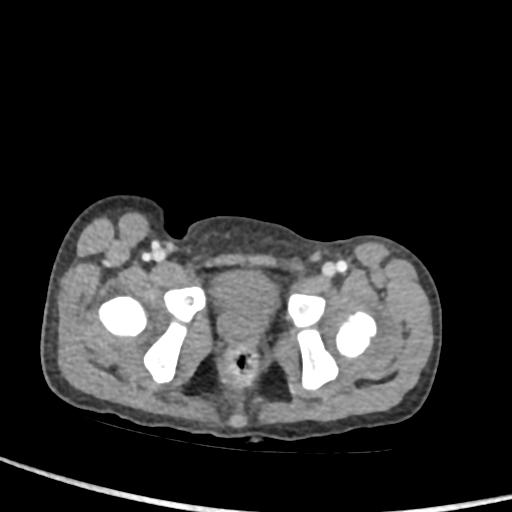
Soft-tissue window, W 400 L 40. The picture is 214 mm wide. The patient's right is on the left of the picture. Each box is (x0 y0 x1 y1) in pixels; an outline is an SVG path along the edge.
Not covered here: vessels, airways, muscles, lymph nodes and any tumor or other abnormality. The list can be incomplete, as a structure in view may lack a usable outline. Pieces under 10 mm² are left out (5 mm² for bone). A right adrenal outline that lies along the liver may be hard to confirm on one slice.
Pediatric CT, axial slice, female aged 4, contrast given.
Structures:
| Organ or tissue | Where |
|---|---|
| Right femoral head | (98 297 146 335) |
| Urinary bladder | outline M236 269L261 271L277 285L280 292L279 303L270 320L258 321L242 313L230 310L218 313L214 310L208 290L210 280L219 274Z |
| Rectum | (222 346 258 391) |
| Left femoral head | (336 311 376 356) |
| Other bones | outline M173 322H177L185 327L186 333L180 346L175 371L172 378L166 382H157L145 366L144 356Z; (164 287 205 321); (288 294 325 327); (297 329 338 389) |
| Outer skin contour | outline M114 195H136L152 201L162 212L163 227L174 239L182 238L189 226L201 220L240 216L278 224L311 241L324 243L329 239L374 235L400 244L426 268L440 302L441 348L426 398L417 410L401 421L294 442L260 435L226 438L189 433L171 426L145 427L113 412L99 414L67 403L49 386L41 364L40 334L48 281L59 247L76 218L93 203Z |